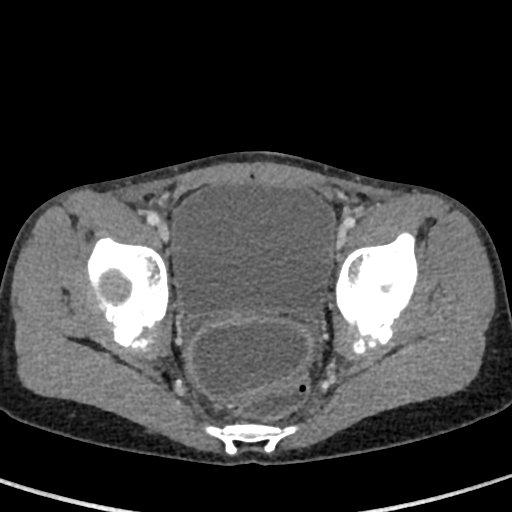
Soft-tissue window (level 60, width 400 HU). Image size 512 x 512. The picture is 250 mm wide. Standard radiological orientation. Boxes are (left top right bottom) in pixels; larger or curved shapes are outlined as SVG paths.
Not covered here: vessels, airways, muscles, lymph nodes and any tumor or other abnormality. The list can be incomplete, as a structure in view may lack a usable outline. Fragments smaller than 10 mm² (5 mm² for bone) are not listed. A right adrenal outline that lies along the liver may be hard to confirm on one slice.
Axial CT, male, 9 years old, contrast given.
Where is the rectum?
Outline M305 374L310 380L309 395L303 405L291 414L274 421L247 419L237 415V409L244 401L276 389Z.
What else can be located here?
- Bladder: outline M227 184L300 188L314 192L331 207L335 227L330 275L325 304L315 319L303 321L270 315H240L198 320L184 311L174 275V214L196 191Z
- Large bowel: outline M242 318H274L301 325L311 341L309 361L303 371L292 379L238 401L210 399L198 389L190 374V343L195 333L206 324Z
- Bone: outline M103 238L150 248L164 264L168 292L165 313L151 327L143 326L134 338L135 341H148L142 348L124 346L117 342L114 339L115 326L106 318V310L100 306L102 298L114 306L123 303L130 296L132 283L115 268L100 275L96 288L89 277L88 261L96 243Z; outline M245 424L270 426L278 428L282 432L285 428L289 427H294L295 430L292 433H289L280 438L276 442L273 449L270 451L265 450V447L269 442L267 438L256 441L233 439L231 442L236 449L234 453H229L226 451L225 442L206 430L208 427L218 428L222 430L226 426Z; outline M403 233H408L414 240L415 283L406 305L389 327L392 331L389 339L383 344L375 339V345L370 346L368 343L372 337L369 334L362 335L357 324L350 323L337 304L339 275L345 260L354 251L389 244Z; (354 339 364 353)
- Body surface (skin): outline M243 151L286 153L366 176L423 186L442 192L467 207L488 232L510 290V408L454 431L392 448L293 467L243 465L230 468L206 467L101 447L1 414V266L28 217L47 200L77 186L207 156Z